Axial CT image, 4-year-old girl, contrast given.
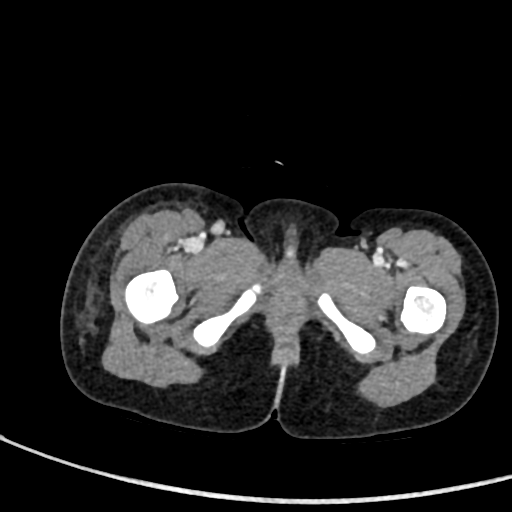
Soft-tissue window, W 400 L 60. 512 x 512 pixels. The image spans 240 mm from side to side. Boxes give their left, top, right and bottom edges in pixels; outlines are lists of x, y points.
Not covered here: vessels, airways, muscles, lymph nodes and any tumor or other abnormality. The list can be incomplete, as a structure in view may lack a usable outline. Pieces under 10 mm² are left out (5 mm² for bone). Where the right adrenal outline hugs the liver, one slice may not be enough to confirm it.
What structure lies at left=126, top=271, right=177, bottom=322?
Right proximal femur.
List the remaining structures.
Left proximal femur: left=401, top=287, right=445, bottom=332
Other bones: outline (255, 285) (258, 285) (260, 288) (258, 292) (254, 293) (254, 302) (246, 311) (238, 315) (231, 321) (214, 344) (206, 347) (201, 345) (194, 338) (193, 332) (198, 325) (207, 319) (227, 313) (234, 306) (242, 294); outline (324, 293) (330, 297) (333, 304) (343, 317) (348, 321) (359, 326) (374, 339) (375, 345) (372, 350) (367, 353) (360, 353) (349, 344) (342, 331) (322, 310) (318, 303) (320, 296)
Skin surface: outline (165, 183) (204, 186) (246, 204) (276, 198) (303, 200) (319, 205) (344, 220) (375, 208) (415, 208) (435, 212) (453, 221) (479, 248) (491, 271) (497, 294) (495, 346) (478, 387) (463, 406) (437, 423) (358, 439) (303, 439) (272, 425) (238, 433) (198, 431) (153, 421) (89, 398) (70, 378) (61, 351) (60, 313) (70, 269) (88, 234) (105, 214) (134, 193)